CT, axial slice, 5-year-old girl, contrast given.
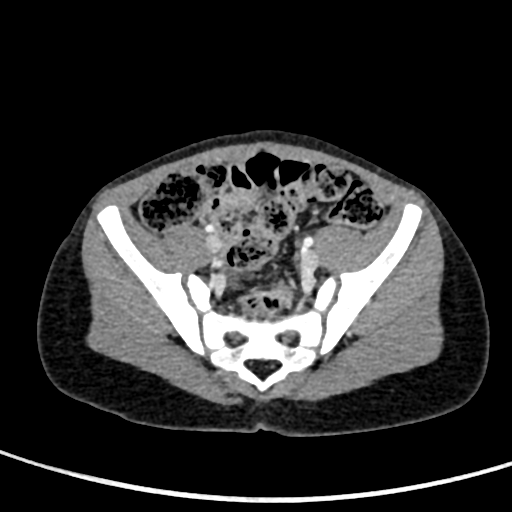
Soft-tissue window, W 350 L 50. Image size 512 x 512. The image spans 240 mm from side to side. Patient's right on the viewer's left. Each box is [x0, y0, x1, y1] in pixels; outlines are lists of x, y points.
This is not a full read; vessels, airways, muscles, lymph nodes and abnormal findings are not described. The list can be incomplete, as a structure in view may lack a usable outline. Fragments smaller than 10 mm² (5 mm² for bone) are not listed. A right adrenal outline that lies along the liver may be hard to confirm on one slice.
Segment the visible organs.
Large intestine: outline 200,162 227,166 228,179 219,198 238,229 252,219 271,195 297,181 316,164 332,164 356,172 378,195 384,214 373,227 352,228 329,223 325,205 303,210 297,216 293,229 279,243 278,253 258,271 251,285 246,289 233,290 227,284 223,253 237,230 227,237 210,219 200,215 188,225 159,234 140,220 139,201 163,176; [236, 283, 293, 318]
Small intestine: outline 260,150 295,160 307,161 310,164 294,180 269,193 246,218 238,220 233,217 222,199 222,193 230,180 229,165 232,162 245,160
Bones: outline 108,206 117,208 130,241 155,269 165,274 181,274 180,284 187,302 197,315 202,354 194,351 186,343 155,298 111,243 97,218 98,214; [188, 274, 210, 311]; outline 211,311 249,323 270,324 314,311 320,316 321,335 316,345 304,347 312,350 315,356 308,365 288,372 282,379 261,390 240,377 236,371 227,370 212,361 211,355 216,350 206,345 203,326 205,314 with a hole 285,329 296,329 301,334 298,347 285,347 274,339 277,332 with a hole 231,330 245,334 249,338 248,342 234,350 225,347 222,335 with a hole 249,357 276,358 283,365 261,382 242,364; [315, 278, 335, 310]; outline 407,204 416,205 421,210 421,214 405,251 333,347 321,353 327,328 327,316 338,300 342,285 340,275 345,272 359,271 374,261 396,232
Skin surface: outline 257,129 302,133 344,148 416,186 441,211 475,266 489,324 485,374 475,393 460,407 418,423 345,435 287,437 267,433 205,433 161,429 127,421 69,397 50,380 37,346 40,297 54,255 87,202 108,182 158,156 206,138